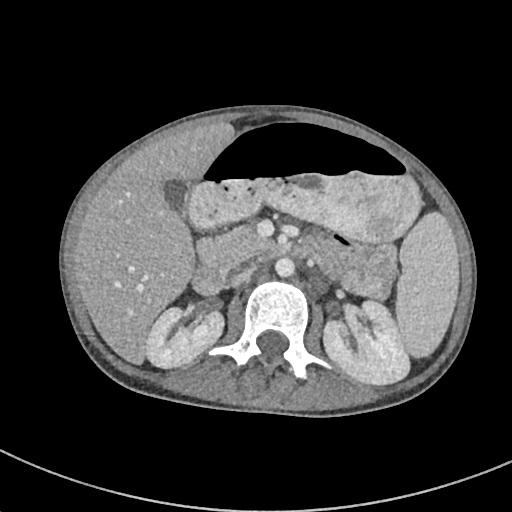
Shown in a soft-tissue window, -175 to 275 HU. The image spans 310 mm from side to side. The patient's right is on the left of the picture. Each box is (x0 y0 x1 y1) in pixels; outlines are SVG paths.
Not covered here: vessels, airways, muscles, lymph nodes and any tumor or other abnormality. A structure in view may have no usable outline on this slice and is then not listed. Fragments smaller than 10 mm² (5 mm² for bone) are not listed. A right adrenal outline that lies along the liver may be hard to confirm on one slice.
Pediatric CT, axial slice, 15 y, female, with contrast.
Structures:
Vertebral canal: (261 335 280 353)
Liver: outline M212 123L231 124L234 130L232 138L197 177L171 174L164 177L158 187V197L166 212L188 227L195 261L185 288L147 328L142 339V362L134 363L112 348L88 312L75 272L80 229L98 189L122 161L159 138Z
Gallbladder: (161 176 190 219)
Spleen: outline M434 211L445 217L455 239L459 259L458 290L451 318L438 344L427 355L415 357L406 349L396 316L397 283L402 272L400 248L408 232L427 213Z
Stomach: outline M284 121L316 122L339 128L366 138L396 155L413 174L422 195L421 210L413 224L392 241L370 243L265 205L254 216L230 225L203 231L193 228L188 218L191 187L214 157L241 132Z
Pancreas: outline M243 225H246L257 236L275 242L278 247L261 251L244 259L223 276L213 265H203L199 262L196 246V241L199 238L219 236Z
Duodenum: (191 266 222 296); outline M297 247H310L311 252L306 258L283 256L270 259L261 263L256 260L257 256L267 252Z
Small bowel: outline M322 233L338 234L365 245L397 247L398 263L395 279L385 300L350 293L318 267L315 245Z
Right kidney: outline M175 306L181 307L184 311L169 333L170 335L180 326H193L213 312H219L222 315L223 329L219 338L193 360L176 367L159 368L153 365L146 355L145 339L158 317L165 310Z
Left kidney: outline M366 300L378 302L387 308L401 336L410 367L408 374L396 382L371 385L359 381L334 363L324 347L323 331L330 320L342 322L347 327L352 341L363 329L372 328L362 306Z
Bone: outline M267 282H282L297 288L303 294L307 306L303 346L309 354L322 360L329 367L312 361L305 366V377L296 376L291 364L283 355L289 347L287 336L271 328L257 335L255 341L260 352L243 364H238L227 354L209 353L214 348L231 345L241 337L248 300L258 286Z
Body surface (skin): outline M250 104L301 106L358 122L421 162L440 181L459 208L471 237L477 271L471 320L452 363L432 385L415 397L391 407L335 417L199 407L138 393L119 384L97 366L80 343L64 301L59 252L68 210L82 186L121 149L165 124L206 110Z